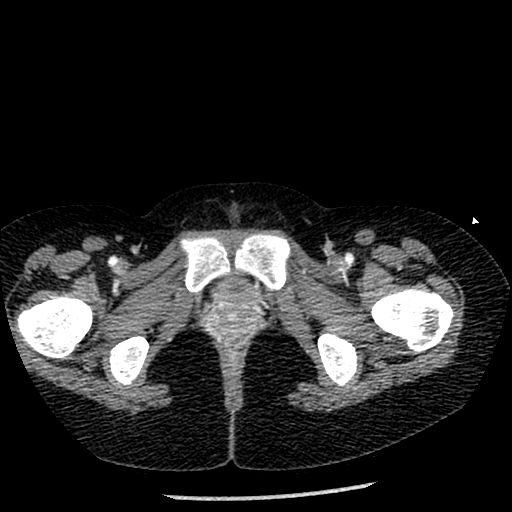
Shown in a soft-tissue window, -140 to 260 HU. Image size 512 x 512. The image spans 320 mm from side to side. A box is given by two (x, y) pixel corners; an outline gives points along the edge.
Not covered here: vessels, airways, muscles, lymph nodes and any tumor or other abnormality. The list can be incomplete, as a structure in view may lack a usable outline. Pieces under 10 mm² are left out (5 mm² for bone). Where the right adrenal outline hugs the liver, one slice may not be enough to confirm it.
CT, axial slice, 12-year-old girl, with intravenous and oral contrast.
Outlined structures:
| Organ or tissue | Where |
|---|---|
| Urinary bladder | (211, 274)-(255, 301) |
| Right proximal femur | outline (63, 297) (74, 298) (86, 304) (91, 311) (91, 321) (88, 330) (73, 346) (72, 351) (63, 356) (55, 357) (38, 351) (25, 339) (18, 324) (18, 318) (21, 313) (38, 304) |
| Left proximal femur | outline (412, 290) (438, 295) (447, 303) (452, 312) (449, 325) (441, 339) (431, 347) (416, 352) (402, 337) (381, 327) (372, 316) (372, 307) (380, 299) |
| Other bones | (109, 336)-(149, 384); (182, 238)-(229, 291); (235, 235)-(289, 289); (317, 333)-(356, 385) |
| Skin surface | outline (220, 182) (278, 184) (333, 207) (383, 204) (419, 208) (442, 216) (471, 234) (508, 279) (510, 296) (487, 363) (460, 407) (423, 431) (374, 453) (342, 463) (292, 471) (252, 471) (234, 466) (207, 471) (147, 471) (110, 463) (87, 447) (48, 404) (16, 345) (1, 297) (1, 229) (31, 212) (70, 204) (97, 204) (140, 214) (179, 190) |